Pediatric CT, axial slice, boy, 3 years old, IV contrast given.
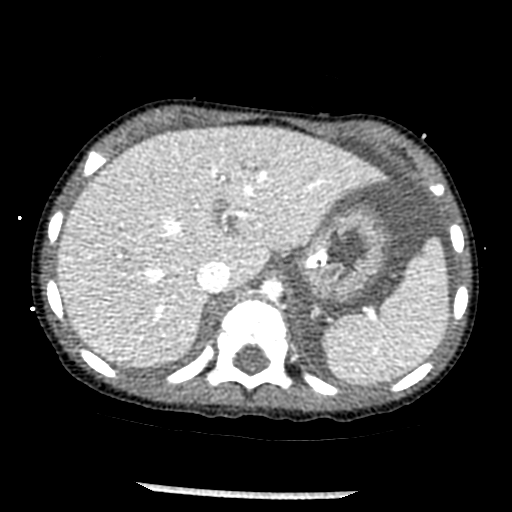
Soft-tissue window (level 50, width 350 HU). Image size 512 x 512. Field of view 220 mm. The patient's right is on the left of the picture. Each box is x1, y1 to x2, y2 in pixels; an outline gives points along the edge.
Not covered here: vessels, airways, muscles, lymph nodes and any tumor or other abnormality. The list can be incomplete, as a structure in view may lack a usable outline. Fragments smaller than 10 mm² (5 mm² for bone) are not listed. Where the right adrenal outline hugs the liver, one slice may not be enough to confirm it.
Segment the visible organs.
Liver at outline [230, 126, 273, 127, 305, 134, 355, 154, 388, 178, 342, 195, 302, 243, 290, 249, 272, 251, 261, 269, 239, 284, 227, 285, 229, 270, 224, 263, 209, 261, 203, 264, 195, 274, 195, 281, 209, 296, 193, 343, 178, 359, 151, 367, 129, 367, 106, 359, 78, 335, 60, 292, 58, 252, 72, 207, 106, 165, 139, 142, 177, 130]. Spinal canal at x1=236 y1=345 x2=266 y2=372. Stomach: outline [358, 204, 374, 207, 385, 220, 389, 232, 387, 260, 376, 279, 360, 294, 346, 300, 323, 299, 302, 275, 299, 258, 333, 217]. Spleen at outline [432, 237, 441, 243, 448, 284, 448, 320, 441, 341, 419, 364, 389, 381, 360, 385, 342, 380, 332, 371, 324, 355, 322, 339, 326, 328, 346, 314, 376, 314, 400, 285, 410, 260]. The bones are at x1=47 y1=281 x2=62 y2=317; x1=48 y1=212 x2=62 y2=241; x1=81 y1=350 x2=114 y2=376; x1=84 y1=152 x2=105 y2=175; outline [207, 346, 209, 346, 212, 349, 212, 356, 195, 375, 189, 379, 176, 383, 168, 380, 168, 377, 173, 373, 194, 361, 204, 351]; outline [247, 300, 258, 300, 280, 313, 287, 344, 283, 359, 283, 373, 290, 380, 287, 387, 265, 381, 248, 388, 235, 380, 221, 381, 213, 385, 207, 379, 217, 366, 218, 337, 224, 331, 222, 322, 225, 316, 237, 304] with a hole [248, 342, 257, 343, 271, 361, 266, 369, 252, 376, 234, 367, 231, 360, 235, 352]; x1=305 y1=375 x2=336 y2=394; x1=392 y1=363 x2=431 y2=391; x1=430 y1=184 x2=443 y2=195; x1=450 y1=225 x2=463 y2=252; x1=454 y1=287 x2=467 y2=318. Skin surface at outline [174, 98, 275, 110, 372, 114, 408, 128, 434, 150, 448, 170, 467, 212, 479, 270, 477, 308, 469, 338, 454, 365, 435, 386, 411, 403, 380, 415, 354, 421, 293, 422, 261, 417, 211, 418, 148, 409, 108, 397, 82, 383, 66, 369, 44, 333, 32, 302, 32, 248, 42, 210, 68, 164, 98, 131, 138, 106].